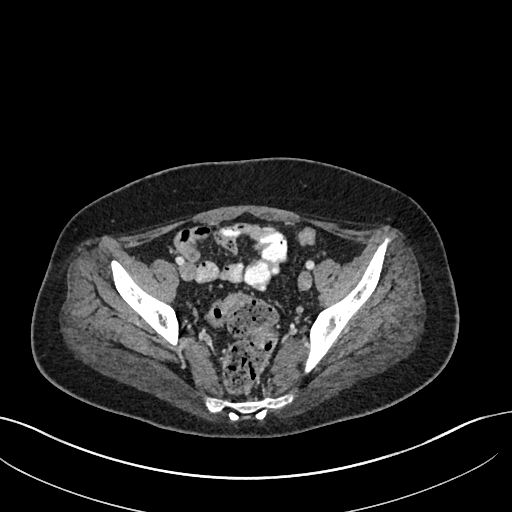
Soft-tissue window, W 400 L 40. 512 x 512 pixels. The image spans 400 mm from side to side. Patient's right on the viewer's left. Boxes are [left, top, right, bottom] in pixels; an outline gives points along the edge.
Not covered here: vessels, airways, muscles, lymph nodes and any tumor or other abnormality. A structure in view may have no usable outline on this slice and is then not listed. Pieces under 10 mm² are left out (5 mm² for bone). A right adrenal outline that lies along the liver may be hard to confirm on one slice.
CT, axial slice, 16-year-old male, contrast given.
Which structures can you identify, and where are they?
- Small intestine: outline 238,222 273,227 286,238 286,260 279,264 279,273 270,278 264,291 242,281 231,282 219,278 198,283 195,280 196,265 186,259 173,243 175,234 185,227 206,225 217,230 with a hole 242,233 255,242 253,247 259,254 259,257 249,265 244,266 240,262 225,263 220,271 210,260 198,261 200,251 196,245 210,235 220,246 236,255 236,238
- Large intestine: outline 235,291 243,292 271,304 279,316 277,322 272,326 265,326 258,329 247,337 240,338 232,337 225,325 213,328 204,319 204,316 214,301 217,299 222,300; outline 305,227 312,228 315,231 315,241 312,245 307,243 301,245 299,242 298,233
- Rectum: outline 264,328 275,329 278,333 277,341 250,392 231,395 225,389 222,381 222,368 226,350 233,342 248,339
- Bones: outline 114,260 143,291 168,305 174,311 178,325 177,341 175,344 170,343 158,333 120,295 114,282 111,267 111,263; outline 286,394 292,396 289,403 284,404 280,407 269,407 265,405 258,407 253,411 247,412 239,411 230,405 225,405 219,410 212,411 206,404 206,398 219,398 222,400 226,400 231,404 257,402 263,401 267,398 277,399; [229, 412, 237, 420]; [256, 410, 266, 419]; outline 386,239 383,261 373,291 346,322 327,351 311,369 306,371 311,343 310,330 317,317 322,311 341,301 355,288 377,249
- Skin surface: outline 255,158 302,158 338,166 386,184 421,207 443,244 459,311 459,329 453,352 437,376 408,397 370,415 284,437 241,438 201,437 162,429 95,407 51,383 34,360 30,327 36,298 54,247 72,217 95,200 162,170 199,162